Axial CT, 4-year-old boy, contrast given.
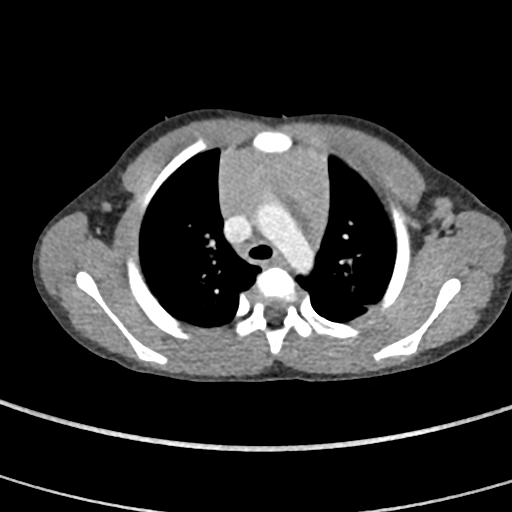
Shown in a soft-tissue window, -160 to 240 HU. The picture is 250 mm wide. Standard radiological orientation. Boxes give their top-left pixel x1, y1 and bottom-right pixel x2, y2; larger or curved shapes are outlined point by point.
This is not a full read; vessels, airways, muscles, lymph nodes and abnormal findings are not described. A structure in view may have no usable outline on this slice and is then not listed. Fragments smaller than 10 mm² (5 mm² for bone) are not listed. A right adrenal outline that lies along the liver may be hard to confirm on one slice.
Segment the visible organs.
| Structure | Location |
|---|---|
| Spinal canal | x1=263 y1=301 x2=286 y2=323 |
| Right lung | outline [212, 151, 218, 153, 217, 207, 221, 217, 221, 235, 240, 260, 257, 267, 258, 271, 253, 282, 237, 293, 237, 306, 228, 321, 201, 325, 177, 316, 154, 292, 142, 261, 140, 235, 150, 204, 164, 183, 187, 162] with a hole [205, 231, 218, 234, 218, 263, 215, 266, 209, 263, 206, 252, 197, 245] with a hole [205, 271, 207, 283, 201, 286, 197, 280]; 28.0 cm² |
| Left lung | outline [332, 162, 354, 174, 368, 188, 393, 243, 391, 272, 383, 292, 376, 298, 360, 301, 357, 305, 362, 311, 342, 321, 321, 315, 312, 305, 310, 291, 300, 282, 300, 279, 309, 280, 314, 275, 316, 259, 330, 223] with a hole [346, 208, 356, 222, 351, 228, 345, 223] with a hole [358, 251, 366, 253, 354, 261, 354, 277, 346, 280, 341, 275, 342, 268, 335, 261] with a hole [350, 281, 365, 289, 357, 290, 355, 294, 349, 295]; 19.1 cm² |
| Thymus | outline [296, 146, 317, 150, 325, 158, 328, 207, 315, 251, 288, 205, 272, 191, 256, 200, 249, 217, 235, 213, 224, 218, 220, 206, 220, 161, 224, 155, 250, 147, 267, 154, 279, 154]; 16.6 cm² |
| Esophagus | x1=263 y1=258 x2=284 y2=268 |
| Bones | outline [80, 272, 85, 272, 91, 277, 102, 300, 126, 330, 142, 345, 163, 356, 166, 359, 164, 363, 159, 363, 151, 360, 144, 360, 138, 356, 130, 341, 105, 310, 93, 297, 78, 286, 76, 276]; outline [130, 262, 136, 268, 141, 280, 150, 294, 176, 322, 176, 326, 179, 330, 187, 337, 176, 337, 161, 329, 149, 318, 132, 292, 129, 277]; outline [200, 140, 205, 146, 176, 167, 160, 183, 148, 201, 144, 204, 146, 194, 165, 167, 184, 150]; x1=237 y1=294 x2=249 y2=315; outline [257, 303, 260, 303, 263, 306, 262, 314, 265, 320, 265, 327, 263, 329, 258, 328, 249, 333, 241, 335, 237, 331, 238, 324, 251, 316, 254, 311, 254, 307]; x1=254 y1=132 x2=290 y2=151; x1=258 y1=267 x2=293 y2=299; outline [306, 297, 309, 299, 309, 304, 312, 309, 319, 316, 330, 322, 348, 326, 357, 333, 353, 336, 336, 337, 326, 333, 319, 333, 310, 324, 309, 327, 311, 330, 309, 334, 303, 336, 292, 325, 285, 333, 279, 350, 276, 353, 273, 353, 266, 333, 281, 330, 285, 327, 284, 320, 288, 314, 288, 308, 291, 306, 295, 308, 298, 316, 307, 322, 308, 320, 302, 314, 300, 308]; outline [453, 278, 459, 281, 459, 290, 426, 328, 421, 335, 415, 351, 410, 354, 389, 355, 377, 360, 374, 357, 376, 353, 412, 334, 425, 323, 434, 310, 436, 300, 442, 286, 448, 280]; outline [394, 211, 401, 218, 402, 224, 405, 229, 409, 250, 408, 264, 406, 275, 399, 293, 391, 304, 384, 307, 384, 299, 392, 279, 398, 254, 398, 236, 394, 218] |
| Skin surface | outline [205, 108, 264, 115, 345, 114, 370, 120, 392, 131, 510, 221, 510, 304, 476, 340, 435, 363, 400, 373, 349, 381, 190, 382, 139, 373, 90, 351, 60, 325, 37, 289, 33, 255, 38, 238, 48, 222, 98, 179, 144, 131, 170, 116] |